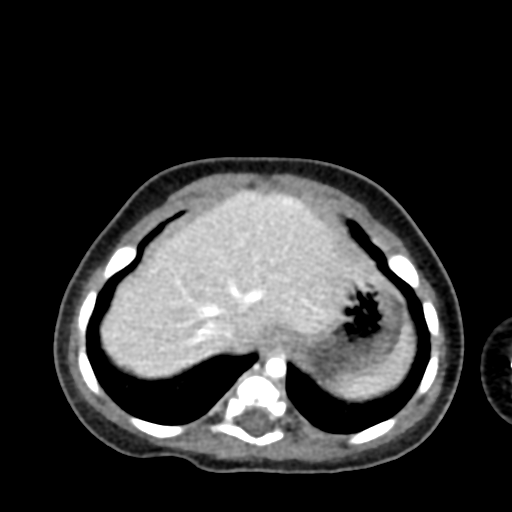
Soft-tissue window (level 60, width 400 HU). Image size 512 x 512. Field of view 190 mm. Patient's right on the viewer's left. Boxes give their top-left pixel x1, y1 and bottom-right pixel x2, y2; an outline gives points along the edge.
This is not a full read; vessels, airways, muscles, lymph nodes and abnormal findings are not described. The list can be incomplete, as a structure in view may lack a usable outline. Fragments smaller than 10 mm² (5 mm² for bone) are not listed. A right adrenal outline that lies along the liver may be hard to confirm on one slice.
Pediatric CT, axial slice, girl, younger than 2 years, contrast given.
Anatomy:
[{"structure": "right lung", "location": ["outline [140, 252, 134, 266, 116, 283, 97, 324, 98, 346, 114, 371, 178, 393, 219, 358, 253, 358, 251, 364, 204, 413, 184, 423, 156, 423, 124, 409, 102, 386, 88, 355, 88, 328, 99, 294, 108, 281, 127, 268]"], "area": "8.7 cm²"},
{"structure": "liver", "location": ["outline [243, 189, 284, 191, 295, 196, 365, 272, 349, 287, 335, 319, 314, 334, 296, 332, 280, 324, 265, 325, 252, 347, 215, 353, 170, 375, 146, 376, 120, 367, 106, 349, 104, 327, 123, 288, 175, 231]"], "area": "41.9 cm²"},
{"structure": "spinal canal", "location": ["x1=239 y1=406 x2=272 y2=434"]},
{"structure": "esophagus", "location": ["x1=259 y1=325 x2=296 y2=352"], "area": "1.1 cm²"},
{"structure": "left lung", "location": ["outline [355, 228, 383, 257, 387, 269, 407, 285, 416, 298, 426, 333, 427, 357, 417, 384, 395, 412, 356, 431, 329, 431, 313, 423, 288, 394, 286, 385, 290, 367, 302, 376, 311, 394, 321, 398, 315, 403, 317, 407, 322, 405, 329, 412, 334, 411, 338, 415, 359, 418, 378, 414, 400, 398, 416, 369, 420, 351, 420, 327, 410, 308, 409, 299, 381, 269, 378, 260, 359, 241, 354, 234]"], "area": "5.0 cm²"},
{"structure": "stomach", "location": ["outline [363, 277, 384, 286, 398, 306, 400, 329, 394, 345, 377, 367, 360, 375, 332, 378, 308, 371, 292, 356, 299, 336, 317, 335, 333, 325, 354, 283]"], "area": "9.1 cm²"},
{"structure": "spleen", "location": ["outline [402, 306, 409, 311, 415, 325, 417, 353, 409, 374, 396, 391, 375, 401, 351, 403, 332, 397, 316, 383, 317, 378, 350, 379, 363, 376, 379, 368, 388, 358, 400, 337]"], "area": "4.6 cm²"},
{"structure": "bones", "location": ["x1=78 y1=291 x2=95 y2=334", "x1=79 y1=348 x2=98 y2=392", "x1=104 y1=247 x2=135 y2=277", "x1=132 y1=418 x2=181 y2=437", "outline [254, 375, 262, 376, 271, 382, 279, 392, 277, 400, 285, 404, 285, 409, 281, 415, 274, 416, 265, 407, 254, 404, 247, 405, 240, 413, 231, 418, 230, 423, 254, 438, 259, 438, 276, 430, 282, 433, 282, 436, 278, 440, 263, 445, 251, 443, 212, 428, 224, 424, 227, 421, 226, 411, 229, 401, 232, 398, 238, 397, 238, 386, 244, 380]", "x1=351 y1=420 x2=394 y2=443", "x1=389 y1=255 x2=418 y2=287", "x1=420 y1=354 x2=437 y2=392", "x1=424 y1=302 x2=438 y2=335"]},
{"structure": "skin surface", "location": ["outline [218, 156, 309, 158, 353, 170, 386, 190, 429, 241, 457, 297, 464, 353, 456, 390, 445, 414, 437, 426, 407, 453, 379, 465, 337, 473, 220, 473, 176, 459, 136, 457, 118, 451, 91, 433, 72, 410, 56, 373, 54, 330, 66, 287, 82, 257, 118, 209, 149, 178, 177, 164]", "outline [508, 320, 510, 320, 511, 326, 510, 333, 501, 339, 491, 351, 485, 364, 485, 376, 487, 379, 489, 389, 494, 399, 505, 412, 510, 414, 510, 419, 507, 419, 502, 416, 492, 407, 477, 383, 477, 380, 480, 376, 478, 359, 482, 351, 484, 341, 495, 328]"]}]